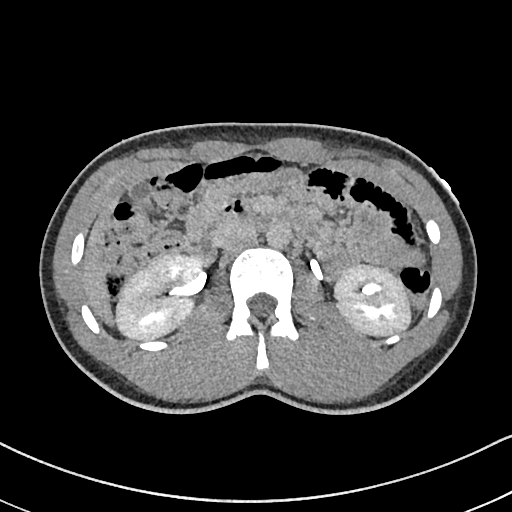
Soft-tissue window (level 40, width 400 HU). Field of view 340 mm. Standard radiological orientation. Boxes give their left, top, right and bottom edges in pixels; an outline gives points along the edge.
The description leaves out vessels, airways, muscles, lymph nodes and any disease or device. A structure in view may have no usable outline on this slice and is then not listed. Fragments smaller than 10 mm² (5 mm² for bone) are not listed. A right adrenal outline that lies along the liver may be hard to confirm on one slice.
CT, axial slice, 15 y, male, contrast given.
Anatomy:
Spinal canal: left=249, top=293, right=274, bottom=314
Liver: outline (118, 194) (119, 197) (109, 213) (102, 236) (103, 281) (113, 319) (113, 325) (110, 326) (95, 313) (88, 301) (84, 288) (83, 265) (88, 239) (94, 223) (101, 211)
Gallbladder: left=129, top=181, right=150, bottom=201
Duodenum: outline (261, 195) (267, 195) (273, 198) (285, 196) (288, 199) (287, 208) (282, 212) (272, 214) (242, 213) (224, 221) (219, 225) (214, 235) (216, 249) (214, 260) (208, 263) (194, 254) (193, 243) (196, 235) (203, 225) (220, 208) (232, 200)
Small intestine: outline (247, 153) (266, 154) (302, 170) (320, 166) (335, 168) (380, 184) (411, 210) (424, 262) (405, 263) (398, 269) (358, 262) (333, 280) (309, 245) (293, 229) (276, 226) (266, 231) (258, 230) (254, 222) (256, 217) (280, 215) (289, 208) (290, 198) (273, 192) (232, 195) (198, 228) (189, 251) (184, 251) (186, 242) (177, 236) (142, 245) (134, 245) (120, 237) (105, 236) (108, 221) (118, 202) (145, 203) (150, 199) (152, 187) (149, 179) (152, 176) (158, 175) (174, 190) (172, 213) (178, 220) (186, 221) (194, 213) (193, 195) (202, 184) (206, 164)
Large intestine: outline (167, 238) (182, 240) (184, 243) (183, 248) (165, 253) (137, 269) (123, 282) (117, 299) (111, 301) (108, 297) (104, 275) (103, 243) (109, 239) (120, 239) (137, 250) (143, 246); outline (196, 161) (200, 162) (203, 166) (203, 176) (199, 185) (191, 195) (193, 205) (192, 213) (188, 218) (180, 219) (174, 213) (178, 194) (176, 190) (164, 180) (164, 177) (169, 172); left=398, top=265, right=431, bottom=309
Right kidney: outline (169, 254) (188, 254) (201, 261) (201, 269) (190, 282) (172, 287) (161, 294) (163, 297) (190, 299) (193, 302) (191, 312) (178, 326) (155, 339) (142, 341) (124, 335) (116, 325) (116, 307) (124, 284) (141, 269)
Left kidney: outline (357, 265) (379, 267) (400, 282) (410, 308) (410, 322) (404, 330) (384, 337) (373, 336) (357, 330) (342, 316) (335, 298) (336, 283) (344, 272)
Bones: left=71, top=234, right=83, bottom=263; outline (84, 305) (87, 306) (98, 325) (99, 331) (97, 333) (92, 331) (84, 321) (81, 311) (82, 306); left=140, top=341, right=166, bottom=351; outline (253, 248) (275, 250) (288, 261) (291, 267) (292, 290) (289, 312) (298, 335) (295, 340) (287, 336) (272, 335) (272, 327) (279, 321) (275, 315) (278, 301) (264, 291) (255, 293) (245, 302) (250, 313) (246, 321) (252, 333) (237, 335) (231, 340) (226, 337) (234, 309) (230, 283) (231, 268) (242, 252); left=256, top=334, right=268, bottom=369; left=386, top=335, right=399, bottom=343; left=426, top=220, right=439, bottom=243; left=428, top=288, right=441, bottom=317
Skin surface: outline (209, 122) (300, 122) (375, 134) (409, 150) (449, 186) (467, 221) (475, 246) (475, 297) (469, 320) (457, 344) (415, 389) (384, 407) (343, 415) (301, 409) (265, 395) (254, 395) (197, 413) (163, 413) (116, 397) (91, 379) (67, 355) (46, 315) (39, 272) (44, 235) (64, 193) (87, 164) (121, 140) (161, 128)